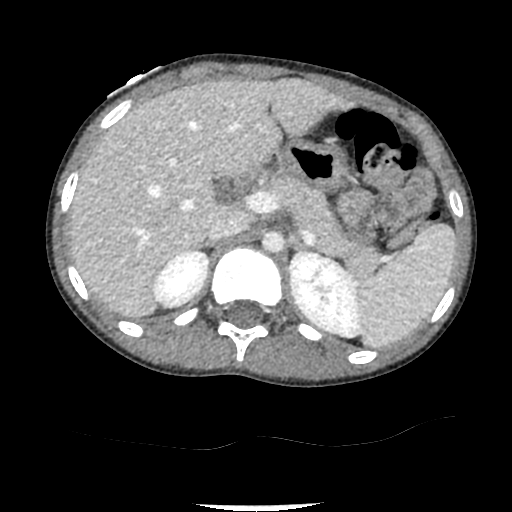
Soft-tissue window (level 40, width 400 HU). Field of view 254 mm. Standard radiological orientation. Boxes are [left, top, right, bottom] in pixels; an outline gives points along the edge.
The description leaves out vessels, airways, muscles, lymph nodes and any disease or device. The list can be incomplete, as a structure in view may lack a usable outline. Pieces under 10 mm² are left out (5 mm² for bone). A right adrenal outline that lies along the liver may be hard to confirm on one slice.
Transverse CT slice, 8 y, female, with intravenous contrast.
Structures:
[{"structure": "spinal canal", "location": ["outline 238,299 252,299 261,305 263,308 263,317 258,324 249,328 240,328 232,324 228,320 228,305 230,302"]},
{"structure": "liver", "location": ["outline 290,77 312,82 353,102 353,105 328,113 311,129 270,149 254,167 211,179 215,204 241,206 253,215 253,220 246,231 209,241 202,247 183,248 170,256 151,279 149,290 157,307 153,313 143,317 125,317 106,308 82,279 72,257 68,237 69,210 76,185 103,136 140,103 180,86 226,79 278,80"]},
{"structure": "gallbladder", "location": ["outline 216,179 223,180 228,184 233,197 233,201 230,204 223,205 215,200 213,183"]},
{"structure": "spleen", "location": ["outline 435,224 449,226 455,237 453,263 441,297 427,317 407,335 383,347 366,346 361,339 358,290 401,254 419,232"]},
{"structure": "stomach", "location": ["outline 298,140 326,144 334,147 341,153 346,163 346,175 340,188 335,191 327,191 286,172 284,169 285,146 290,142"]},
{"structure": "pancreas", "location": ["outline 282,175 295,177 322,192 338,230 348,239 370,246 380,253 381,261 368,277 360,279 353,275 345,267 342,257 334,257 316,250 315,235 293,224 270,189 272,181"]},
{"structure": "duodenum", "location": ["outline 277,148 281,153 283,171 281,173 263,177 257,180 245,192 238,190 234,185 234,179 240,174 255,169 272,150"]},
{"structure": "small intestine", "location": ["outline 420,165 427,166 433,171 437,194 434,204 388,234 379,227 376,230 377,240 374,242 359,242 352,239 344,230 336,212 336,195 352,186 363,187 373,195 378,188 399,188"]},
{"structure": "large intestine", "location": ["outline 353,106 385,114 395,122 404,140 412,141 419,147 416,167 398,187 366,185 355,176 352,170 352,147 347,141 339,139 332,129 334,118", "outline 435,206 439,206 444,210 444,216 442,220 422,228 402,247 395,250 389,250 386,248 386,240 392,234"]},
{"structure": "right kidney", "location": ["outline 190,249 201,251 208,257 205,281 199,291 187,302 174,308 164,308 154,299 152,292 154,279 160,269 171,258 184,250"]},
{"structure": "left kidney", "location": ["outline 301,251 312,251 333,259 352,279 360,319 360,328 355,337 343,337 322,330 308,320 296,305 290,288 289,266 291,258"]},
{"structure": "bones", "location": ["[61, 174, 77, 210]", "[68, 267, 87, 298]", "[101, 101, 129, 128]", "[119, 321, 142, 336]", "[174, 308, 197, 325]", "outline 237,248 259,252 275,265 280,278 281,296 273,305 265,305 249,298 234,299 224,303 219,303 216,300 212,289 216,266 225,254", "outline 222,322 228,322 240,329 249,329 257,325 260,325 267,331 267,334 262,337 255,337 247,345 243,353 243,358 241,360 238,360 235,342 228,335 223,335 218,332 218,329", "[299, 324, 321, 340]", "[348, 350, 376, 364]", "[432, 288, 453, 321]", "[449, 192, 462, 216]"]},
{"structure": "skin surface", "location": ["outline 215,53 282,58 355,74 416,106 442,134 467,180 473,199 475,260 467,293 455,317 437,340 413,360 368,379 316,387 279,385 237,375 174,375 150,369 118,353 95,336 66,304 48,262 46,217 54,178 70,142 98,105 128,80 176,60"]}]